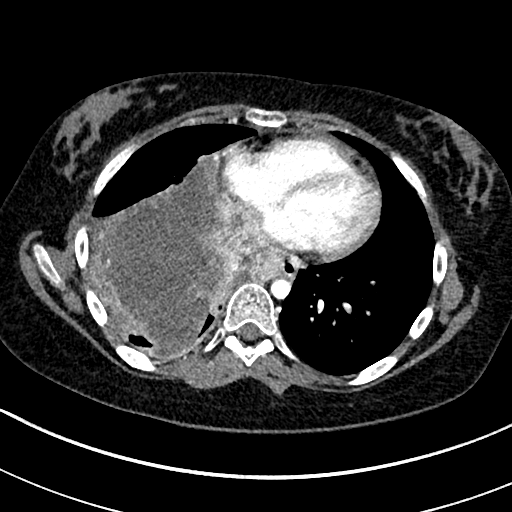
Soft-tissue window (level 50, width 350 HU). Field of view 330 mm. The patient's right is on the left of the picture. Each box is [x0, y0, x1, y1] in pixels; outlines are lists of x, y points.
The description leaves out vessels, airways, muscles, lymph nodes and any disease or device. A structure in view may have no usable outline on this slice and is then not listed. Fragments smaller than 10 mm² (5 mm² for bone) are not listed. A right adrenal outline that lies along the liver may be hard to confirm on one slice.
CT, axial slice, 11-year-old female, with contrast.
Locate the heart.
Outline 274,132 312,132 332,136 353,148 372,168 380,188 379,216 371,234 353,252 325,262 294,255 267,237 255,208 231,198 221,189 218,175 227,149 246,138.
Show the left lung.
Outline 343,136 369,144 394,164 419,198 434,243 431,288 423,308 402,340 387,355 359,371 333,374 313,367 298,355 284,337 279,317 282,304 300,270 348,257 368,241 380,222 383,197 376,171 with a hole 320,298 324,301 324,309 319,314 316,306 with a hole 345,301 352,307 350,313 342,306.
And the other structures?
- Spinal canal: [242, 324, 258, 341]
- Right lung: outline 209,125 240,126 254,132 210,153 202,153 180,179 166,187 112,213 95,214 96,203 108,183 141,148 174,130
- Esophagus: [281, 259, 295, 277]
- Right breast: outline 158,76 202,80 213,87 215,97 207,105 157,123 117,145 85,184 75,191 56,189 46,180 41,166 42,149 52,127 62,115 101,90
- Left breast: outline 399,105 416,106 447,117 469,133 498,166 508,187 509,200 489,241 473,241 455,231 444,218 438,196 417,163 375,132 375,116
- Bones: outline 37,245 41,246 49,256 51,264 57,271 59,277 57,282 50,281 38,269 38,261 34,252 34,247; [75, 228, 88, 267]; outline 89,291 96,296 105,310 106,320 102,325 100,325 95,320 88,306 87,293; outline 128,149 128,151 126,152 130,153 129,156 105,182 100,190 97,193 95,193 94,189 96,182 103,170 113,159 123,151; outline 119,346 126,346 141,352 145,355 154,368 152,370 145,370 130,365 117,352 116,349; [206, 329, 223, 350]; [224, 284, 276, 334]; outline 231,335 234,336 244,348 255,348 265,339 270,341 273,345 273,348 270,351 259,355 250,365 247,365 233,350 225,345 226,338; [246, 109, 286, 126]; [276, 334, 293, 357]; outline 387,357 394,357 396,360 394,364 384,373 365,383 350,383 356,379 363,370; outline 395,157 403,161 416,175 425,193 424,196 422,196 399,169 393,159; outline 426,308 431,309 431,318 423,331 417,337 414,338 410,334 410,329 420,313; [433, 244, 447, 282]
- Skin surface: outline 198,70 268,74 390,94 447,116 490,153 510,182 511,189 511,321 484,371 462,395 435,409 366,427 292,435 224,433 179,427 114,410 43,377 1,344 0,205 40,137 63,112 101,88 142,76